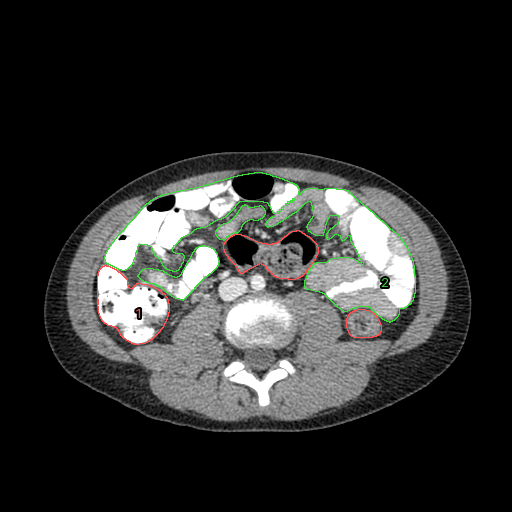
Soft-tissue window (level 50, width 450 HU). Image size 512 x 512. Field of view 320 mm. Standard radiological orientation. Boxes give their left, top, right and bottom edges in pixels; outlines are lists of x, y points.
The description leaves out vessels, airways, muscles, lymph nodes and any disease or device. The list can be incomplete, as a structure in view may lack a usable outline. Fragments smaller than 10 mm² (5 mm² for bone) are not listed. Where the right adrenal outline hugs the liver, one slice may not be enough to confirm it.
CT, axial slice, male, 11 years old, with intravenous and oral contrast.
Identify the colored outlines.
1: large bowel
2: small bowel
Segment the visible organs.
Small bowel: outline (254, 172) (292, 182) (298, 186) (299, 194) (307, 188) (348, 190) (397, 233) (409, 250) (415, 276) (411, 303) (400, 308) (398, 316) (389, 322) (367, 306) (343, 311) (323, 293) (306, 289) (304, 280) (314, 263) (337, 257) (361, 261) (349, 235) (342, 241) (337, 234) (326, 238) (328, 230) (339, 220) (337, 215) (329, 216) (323, 235) (308, 231) (306, 226) (313, 215) (309, 201) (268, 227) (266, 221) (275, 214) (266, 202) (240, 201) (225, 217) (195, 229) (173, 246) (174, 252) (184, 255) (176, 271) (166, 269) (146, 244) (137, 247) (132, 264) (125, 270) (105, 262) (105, 253) (117, 235) (153, 198); outline (202, 245) (209, 246) (215, 250) (219, 260) (218, 265) (183, 300) (171, 296) (159, 286) (143, 281) (137, 276) (142, 269) (153, 268) (163, 270) (176, 277) (181, 273) (194, 249); outline (244, 204) (249, 207) (261, 205) (265, 210) (264, 216) (258, 220) (250, 219) (246, 221) (237, 233) (234, 232) (230, 234) (224, 240) (219, 239) (215, 234) (216, 229) (221, 224) (228, 222)
Large bowel: outline (104, 265) (120, 272) (127, 279) (130, 288) (136, 283) (147, 284) (157, 288) (167, 297) (169, 303) (167, 319) (160, 331) (149, 341) (139, 344) (131, 343) (123, 338) (115, 327) (101, 320) (97, 306) (97, 275); outline (296, 230) (309, 236) (317, 244) (318, 253) (306, 272) (295, 279) (276, 277) (260, 263) (240, 273) (223, 249) (224, 242) (234, 234) (241, 234) (258, 242) (271, 244); left=346, top=309, right=381, bottom=337
Bone: outline (282, 360) (286, 360) (292, 366) (294, 371) (292, 373) (289, 372) (285, 377) (275, 381) (270, 386) (268, 390) (269, 403) (264, 406) (260, 405) (258, 393) (252, 387) (243, 383) (232, 381) (230, 380) (230, 376) (224, 375) (224, 370) (233, 362) (237, 361) (243, 364) (243, 368) (248, 373) (250, 373) (257, 380) (261, 381) (270, 371) (277, 369) (280, 366) (279, 363); left=226, top=299, right=291, bottom=343
Body surface (skin): outline (262, 151) (314, 154) (365, 168) (408, 193) (442, 226) (461, 258) (471, 297) (467, 333) (449, 366) (427, 385) (392, 405) (352, 421) (307, 431) (223, 432) (169, 423) (135, 411) (73, 377) (60, 364) (48, 341) (44, 300) (56, 259) (76, 227) (109, 196) (148, 172) (205, 154)